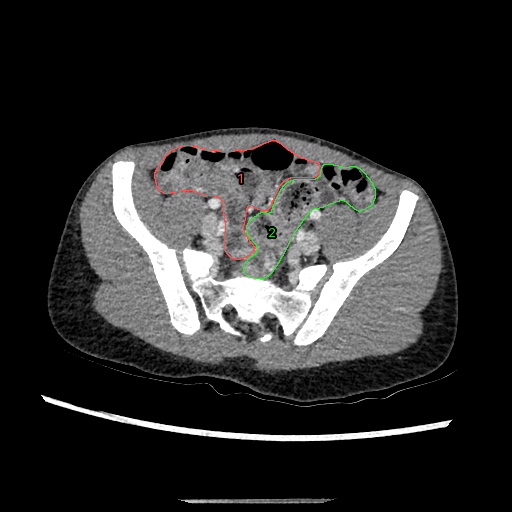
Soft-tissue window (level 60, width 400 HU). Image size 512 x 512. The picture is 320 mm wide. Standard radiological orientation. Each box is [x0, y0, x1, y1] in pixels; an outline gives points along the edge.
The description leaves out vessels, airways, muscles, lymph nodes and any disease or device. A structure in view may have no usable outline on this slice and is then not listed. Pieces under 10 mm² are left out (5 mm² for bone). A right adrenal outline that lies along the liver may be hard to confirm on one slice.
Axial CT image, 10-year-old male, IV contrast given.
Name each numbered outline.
1: small bowel
2: large bowel
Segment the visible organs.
- Small bowel: outline 270,140 276,140 303,158 318,162 319,172 314,177 286,179 267,210 249,205 243,229 255,248 243,258 232,258 224,249 225,221 220,198 192,190 163,193 156,186 154,172 170,150 182,145 233,151 249,149
- Large bowel: outline 323,164 360,168 375,188 373,203 360,211 343,200 312,209 294,232 273,271 264,278 246,275 244,263 257,249 246,232 248,221 260,212 271,211 286,182 314,179 320,174
- Bone: outline 118,161 131,161 134,164 131,194 140,221 156,239 175,250 184,285 195,305 199,321 199,328 192,334 182,333 170,321 166,301 147,252 115,215 112,167; outline 185,248 211,255 214,261 208,275 217,282 238,276 248,277 267,281 290,292 300,282 298,274 304,268 325,265 326,270 313,289 307,292 311,304 305,317 289,335 285,334 274,313 266,311 258,321 252,321 241,318 236,308 227,303 220,308 220,313 223,320 239,333 234,334 224,330 217,321 206,315 202,300 193,288 193,281 186,270 183,259; [260, 334, 271, 341]; outline 404,190 412,192 418,198 398,246 383,261 360,277 318,338 305,345 296,344 294,340 297,333 311,313 324,284 333,273 333,265 363,255 381,239 392,222 400,194
- Body surface (skin): outline 242,127 293,131 322,138 407,176 424,190 443,226 457,287 455,338 447,357 436,370 420,379 374,393 334,400 291,401 263,395 220,379 171,378 145,373 87,355 72,347 59,334 48,312 50,273 70,207 94,170 113,153 132,144